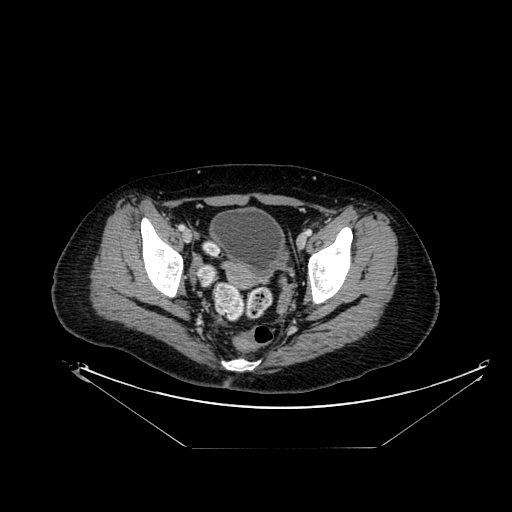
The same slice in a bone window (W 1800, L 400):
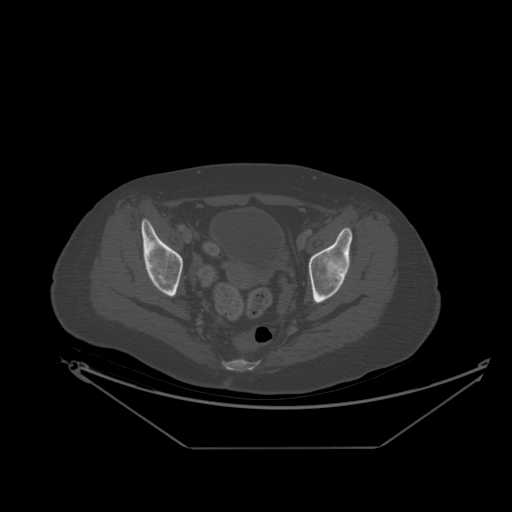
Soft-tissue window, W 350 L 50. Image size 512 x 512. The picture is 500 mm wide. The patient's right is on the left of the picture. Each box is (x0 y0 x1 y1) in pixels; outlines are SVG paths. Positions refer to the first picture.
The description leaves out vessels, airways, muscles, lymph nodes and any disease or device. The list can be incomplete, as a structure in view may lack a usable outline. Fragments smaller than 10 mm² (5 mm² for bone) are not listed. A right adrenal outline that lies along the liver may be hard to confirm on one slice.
Pediatric CT, axial slice, female aged 16, IV and oral contrast given.
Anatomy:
[{"structure": "gonads (ovaries)", "location": ["outline M193 252L197 253L202 259V261L197 266L195 271V286H193L189 278V269L191 265Z", "(221 261 230 268)", "outline M285 252L288 255L292 264L294 275L290 276L282 270H276L272 274L270 279L262 284L259 281V276L263 277L267 275L272 268L279 263Z", "outline M283 275L285 276L289 285L295 283L296 286L288 307L281 314H278L277 303L282 289L279 284V278Z"]},
{"structure": "large intestine", "location": ["(197 264 217 287)", "(201 240 223 258)", "(212 281 243 321)", "(246 286 272 318)"]},
{"structure": "urinary bladder", "location": ["outline M254 206L271 216L284 235V245L278 260L262 275L242 263L231 260L209 233L212 219L220 212Z"]},
{"structure": "uterus and cervix", "location": ["(225 263 257 289)"]},
{"structure": "rectum", "location": ["(232 324 274 353)"]},
{"structure": "bones", "location": ["outline M144 218L153 226L158 237L181 256L183 264L182 271L177 290L173 296L166 295L160 291L152 283L145 269L141 236V222Z", "outline M240 359L245 360L247 362H259L252 369H245L242 371L236 369H228L222 363H227L233 360Z", "(308 227 352 303)"]},
{"structure": "skin surface", "location": ["outline M237 163L289 164L318 170L371 188L401 212L429 255L439 293L437 319L427 337L408 357L355 379L313 391L247 393L181 381L128 353L84 341L62 326L54 312L50 293L54 268L80 221L106 195L145 176Z"]}]